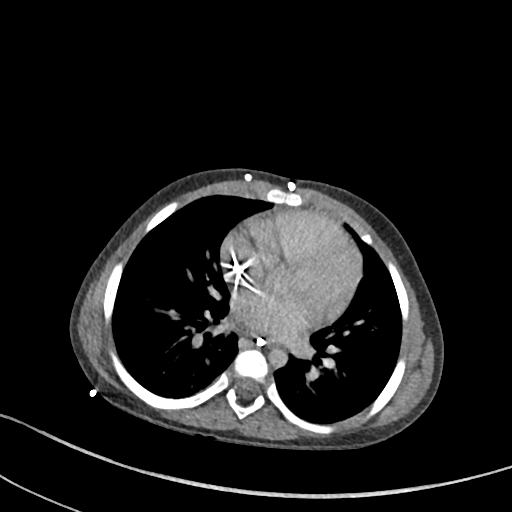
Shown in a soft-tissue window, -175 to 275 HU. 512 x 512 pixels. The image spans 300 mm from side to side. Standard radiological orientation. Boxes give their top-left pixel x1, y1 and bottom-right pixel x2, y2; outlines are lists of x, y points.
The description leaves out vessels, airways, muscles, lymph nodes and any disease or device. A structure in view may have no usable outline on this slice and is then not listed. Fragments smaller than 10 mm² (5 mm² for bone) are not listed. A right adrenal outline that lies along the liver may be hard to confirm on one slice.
CT, axial slice, boy aged 3, contrast given.
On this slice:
The spinal canal is at x1=234 y1=378 x2=259 y2=402. The right lung is at outline [210, 196, 234, 196, 260, 200, 269, 205, 232, 226, 219, 244, 217, 259, 211, 261, 212, 268, 220, 272, 228, 292, 227, 312, 216, 319, 209, 309, 204, 308, 201, 318, 187, 321, 172, 307, 165, 309, 154, 305, 151, 309, 170, 320, 181, 321, 181, 327, 187, 331, 163, 352, 165, 354, 187, 338, 190, 339, 191, 350, 199, 350, 206, 335, 211, 346, 221, 334, 225, 338, 235, 335, 237, 352, 220, 373, 192, 393, 182, 397, 159, 395, 145, 387, 127, 369, 116, 347, 112, 317, 118, 287, 136, 247, 150, 231, 185, 206] with a hole [186, 266, 194, 277, 193, 283, 185, 276] with a hole [206, 271, 210, 282, 224, 296, 220, 302, 205, 290, 203, 274]. The left lung is at outline [361, 242, 383, 263, 397, 297, 401, 336, 395, 364, 377, 396, 356, 413, 328, 423, 309, 421, 284, 402, 274, 374, 292, 358, 301, 360, 305, 365, 303, 383, 317, 398, 319, 396, 312, 385, 324, 376, 325, 370, 342, 383, 335, 357, 344, 351, 329, 343, 321, 353, 310, 339, 314, 333, 324, 329, 330, 330, 323, 337, 325, 340, 338, 333, 340, 328, 336, 329, 334, 323, 352, 303, 365, 275] with a hole [361, 317, 366, 322, 353, 326, 352, 332, 343, 338, 340, 333, 343, 325]. Heart at outline [286, 206, 333, 216, 356, 243, 362, 258, 362, 272, 349, 303, 336, 319, 285, 347, 265, 333, 242, 327, 233, 320, 231, 294, 220, 266, 219, 251, 226, 235, 240, 222, 260, 212]. Esophagus at x1=247 y1=332 x2=271 y2=353. Skeleton at outline [117, 266, 121, 268, 121, 273, 111, 311, 109, 315, 106, 315, 104, 311, 104, 295, 108, 280, 113, 270]; outline [115, 359, 139, 385, 149, 392, 162, 398, 178, 400, 192, 397, 212, 386, 222, 375, 226, 377, 227, 384, 220, 391, 192, 407, 180, 407, 174, 409, 155, 407, 139, 397, 126, 385, 116, 369, 114, 363]; x1=148 y1=204 x2=175 y2=228; outline [231, 390, 235, 395, 235, 402, 242, 408, 247, 408, 251, 406, 258, 397, 261, 397, 263, 399, 263, 402, 254, 411, 240, 417, 231, 406, 228, 400, 227, 394]; x1=236 y1=350 x2=267 y2=379; x1=268 y1=190 x2=301 y2=205; outline [272, 385, 275, 387, 275, 390, 281, 402, 293, 415, 304, 422, 316, 426, 326, 427, 329, 430, 324, 433, 313, 431, 301, 427, 289, 420, 268, 395, 268, 389]; x1=363 y1=235 x2=370 y2=241; outline [400, 362, 403, 363, 403, 374, 395, 391, 380, 409, 375, 412, 372, 412, 376, 400]; outline [391, 266, 394, 267, 397, 271, 407, 295, 407, 314, 405, 316, 402, 313, 394, 281, 390, 272]. Outer skin contour: outline [222, 168, 260, 170, 336, 186, 375, 207, 400, 233, 427, 286, 443, 340, 443, 364, 437, 389, 426, 408, 404, 429, 379, 443, 352, 449, 280, 449, 243, 445, 156, 425, 111, 405, 90, 384, 72, 347, 70, 317, 91, 265, 125, 221, 159, 190, 190, 174].